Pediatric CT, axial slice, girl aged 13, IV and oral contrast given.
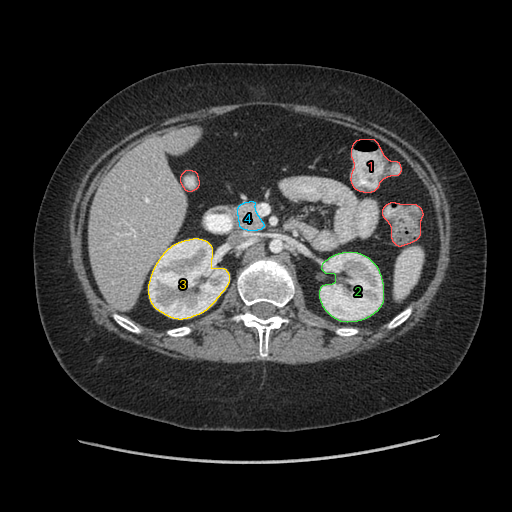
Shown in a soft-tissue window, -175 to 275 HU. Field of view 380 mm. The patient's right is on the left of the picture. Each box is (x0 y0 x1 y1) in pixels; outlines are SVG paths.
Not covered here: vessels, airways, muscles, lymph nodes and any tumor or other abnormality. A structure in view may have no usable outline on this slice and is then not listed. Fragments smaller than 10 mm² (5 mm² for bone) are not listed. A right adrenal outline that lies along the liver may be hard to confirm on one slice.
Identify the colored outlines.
1: large bowel
2: left kidney
3: right kidney
4: pancreas
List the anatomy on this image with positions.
- Vertebral canal: (252 302 275 319)
- Liver: outline M191 124L201 128L196 142L182 153H165L187 196L185 216L152 264L133 308L127 312L119 311L106 301L92 271L88 251V218L92 200L104 177L126 152L156 134Z
- Spleen: (392 243 425 303)
- Pancreas: (237 201 264 230)
- Duodenum: (202 205 236 234); outline M292 219L298 220L317 229V235L312 239H307L300 230H290L285 228L283 225L284 223Z
- Small bowel: outline M295 175L335 180L350 188L358 199L365 196L374 198L378 204L379 217L372 234L365 239L356 237L330 250L315 249L312 243L320 232L333 229L337 208L320 201L299 203L285 197L278 187V181Z
- Large bowel: (180 170 199 191); (350 139 401 192); (382 202 423 246)
- Right kidney: outline M193 238L205 240L211 245V267L226 269L229 282L203 312L182 319L173 318L153 306L148 294V284L152 271L163 253L172 245Z
- Left kidney: outline M342 252H357L368 257L377 266L383 283L381 306L370 316L357 321L347 322L334 318L324 309L319 298L320 287L335 281L333 273H325L321 269L322 263L329 257Z
- Bone: (114 315 139 331); (168 327 189 336); outline M246 313H249L264 320L275 316L283 320H287L283 321L278 328H272L269 331L266 355H261L260 353V339L257 329L254 326H247L241 318L236 319L237 316Z; (238 260 293 307); (337 328 357 335); (389 309 410 327)
- Body surface (skin): outline M216 62L305 64L369 76L407 97L447 141L463 166L479 202L487 259L477 329L462 360L441 384L402 407L351 423L292 433L208 431L152 421L110 407L82 389L63 369L42 325L34 278V233L48 183L78 132L111 97L154 74Z